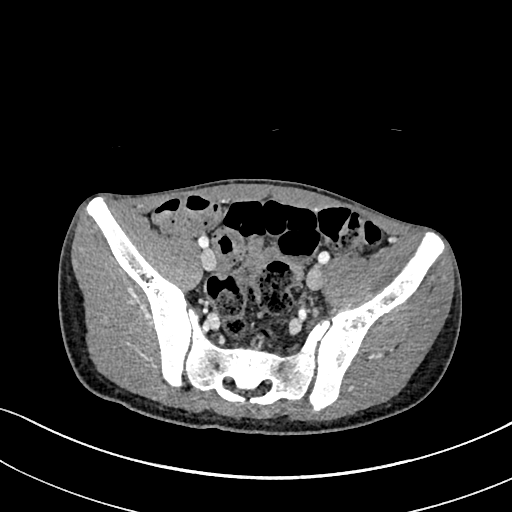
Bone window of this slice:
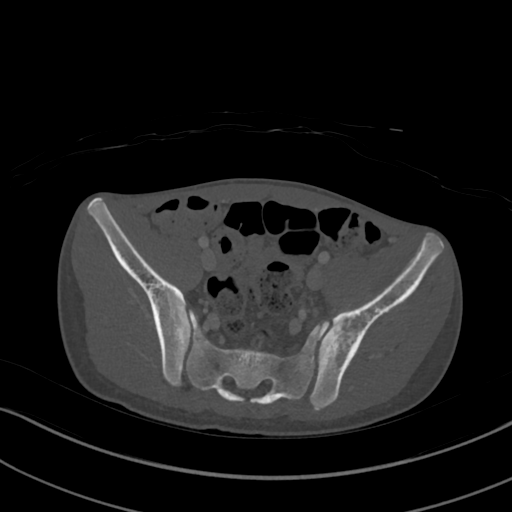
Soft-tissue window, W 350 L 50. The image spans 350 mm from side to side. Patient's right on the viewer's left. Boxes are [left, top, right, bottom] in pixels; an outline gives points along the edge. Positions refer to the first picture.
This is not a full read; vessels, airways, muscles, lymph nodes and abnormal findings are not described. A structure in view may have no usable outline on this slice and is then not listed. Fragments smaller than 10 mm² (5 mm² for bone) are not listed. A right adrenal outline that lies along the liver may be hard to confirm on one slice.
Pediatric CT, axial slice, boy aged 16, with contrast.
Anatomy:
[{"structure": "small intestine", "location": ["outline 183,194 200,194 215,202 274,198 313,209 321,243 303,273 303,284 294,283 293,266 283,257 272,257 251,267 218,271 217,257 208,233 182,237 160,232 150,219 152,209"]},
{"structure": "large intestine", "location": ["outline 273,259 282,259 291,266 294,299 291,311 286,316 275,319 250,303 245,307 246,318 252,325 270,328 274,340 266,343 248,336 239,340 229,338 206,296 204,280 212,274 250,269", "[317, 206, 384, 253]"]},
{"structure": "bones", "location": ["outline 98,197 138,253 164,279 181,290 185,310 191,310 197,317 204,338 223,350 253,350 276,356 296,354 318,324 327,321 329,329 332,318 341,311 359,307 382,292 407,266 427,233 434,234 443,243 443,248 415,290 379,316 367,329 342,376 338,395 331,403 315,410 310,401 318,372 320,338 313,351 312,375 299,398 281,397 269,404 252,403 250,399 265,395 272,389 273,382 265,378 254,387 239,387 228,375 221,379 222,387 244,399 242,402 230,401 214,388 203,390 190,380 186,361 192,349 191,335 183,357 180,384 172,385 164,377 148,298 118,263 102,230 86,208"]},
{"structure": "skin surface", "location": ["outline 234,178 285,180 315,186 386,216 430,228 446,240 459,272 461,319 447,368 422,400 396,415 351,431 312,437 274,437 167,423 104,399 83,385 66,353 58,313 60,255 78,208 96,194 172,192"]}]